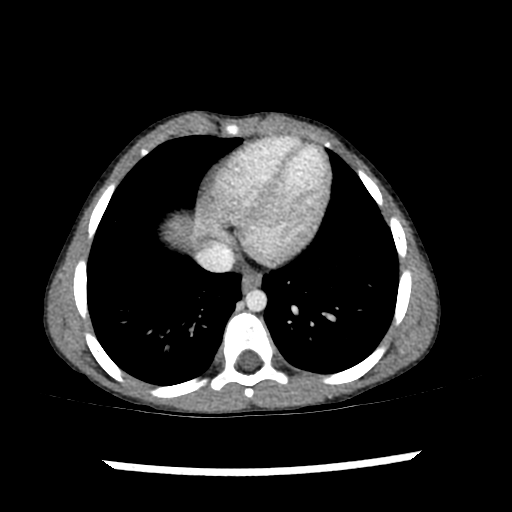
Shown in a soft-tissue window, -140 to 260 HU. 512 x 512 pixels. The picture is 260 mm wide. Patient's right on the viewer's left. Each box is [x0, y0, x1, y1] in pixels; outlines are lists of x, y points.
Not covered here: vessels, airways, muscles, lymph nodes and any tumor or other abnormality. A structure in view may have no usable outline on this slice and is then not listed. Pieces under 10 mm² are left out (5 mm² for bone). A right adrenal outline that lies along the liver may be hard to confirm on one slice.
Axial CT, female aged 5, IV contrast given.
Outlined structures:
Spinal canal: [238, 350, 260, 370]
Right lung: outline 195,135 238,138 240,143 208,168 189,206 170,209 160,218 156,228 157,239 170,251 189,257 209,272 238,274 241,277 241,297 225,324 221,342 209,366 191,379 158,385 122,369 98,340 88,310 88,258 110,199 128,172 160,144
Left lung: outline 330,151 350,167 377,205 395,246 398,280 391,321 375,348 350,367 319,373 296,367 276,346 264,319 268,296 262,288 262,279 300,255 320,229 331,199 333,174
Heart: outline 276,135 295,136 318,146 327,157 331,183 323,215 311,239 286,261 268,267 221,240 197,239 194,234 195,216 199,191 208,171 240,146
Esophagus: [242, 271, 261, 294]
Liver: [161, 212, 204, 253]
Bones: [73, 261, 86, 317]; outline 86,334 89,334 95,338 108,357 118,368 120,371 120,376 122,380 121,381 112,377 96,360 87,344; outline 111,185 113,185 113,190 109,200 93,233 90,236 88,231 88,225 93,209 102,194; outline 190,380 195,380 197,382 205,380 205,382 192,392 179,396 164,398 154,395 152,393 154,390 158,388 172,386; outline 241,313 255,316 261,322 272,350 270,365 275,371 286,377 287,381 285,383 267,378 253,385 243,385 231,381 218,390 211,386 212,381 225,369 224,340 228,324 233,317 with a hole 246,348 256,351 265,362 259,371 251,375 241,374 233,368 238,354; outline 381,348 383,348 383,352 379,359 364,374 358,378 350,382 345,382 341,384 331,384 326,383 324,381 326,378 329,378 334,374 337,374 355,366; [359, 171, 382, 204]; [390, 218, 406, 256]; [395, 271, 411, 323]
Skin surface: outline 187,111 233,115 282,112 303,116 337,132 383,176 415,227 438,289 438,330 433,344 420,361 393,379 337,403 287,412 181,415 122,400 94,384 58,355 44,326 44,298 56,260 84,202 108,166 137,135 163,118